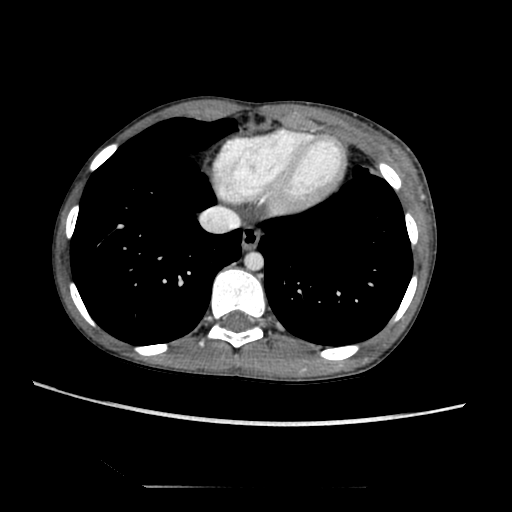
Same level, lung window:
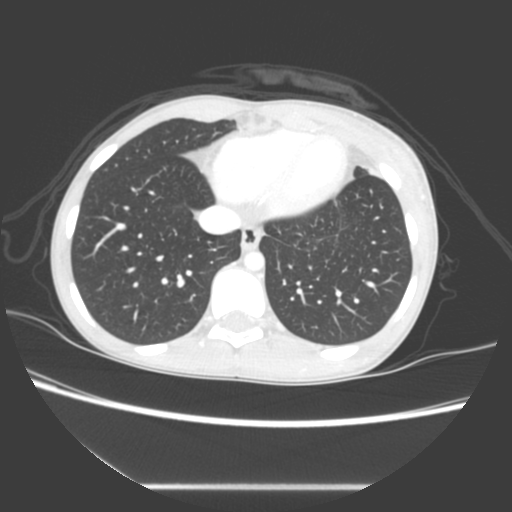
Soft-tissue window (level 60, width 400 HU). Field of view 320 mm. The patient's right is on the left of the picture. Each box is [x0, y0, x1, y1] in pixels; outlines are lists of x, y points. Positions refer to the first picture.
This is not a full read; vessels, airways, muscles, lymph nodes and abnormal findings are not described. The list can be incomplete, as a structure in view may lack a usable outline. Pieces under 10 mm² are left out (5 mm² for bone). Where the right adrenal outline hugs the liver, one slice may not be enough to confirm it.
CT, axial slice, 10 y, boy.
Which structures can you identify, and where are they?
| Organ or tissue | Where |
|---|---|
| Spinal canal | [225, 310, 250, 331] |
| Right lung | outline 171,118 190,118 199,122 234,121 232,131 206,147 184,155 207,179 215,199 213,204 195,211 193,217 210,234 240,230 241,253 213,276 207,306 191,330 161,343 137,345 109,333 90,314 72,275 70,245 80,201 92,174 131,138 with a hole 117,223 123,223 126,226 111,234 110,232 with a hole 178,274 184,279 180,288 177,286 |
| Left lung | outline 357,166 384,180 399,201 411,251 411,276 397,308 376,333 342,345 315,343 289,331 270,306 264,285 264,256 258,248 260,239 265,235 262,225 275,218 303,214 332,198 354,178 352,173 |
| Heart | outline 283,128 326,134 341,143 345,151 345,168 339,185 312,205 280,215 270,214 252,203 233,205 221,199 214,192 209,176 210,164 217,151 235,138 |
| Esophagus | [242, 225, 259, 250] |
| Skeleton | [66, 206, 77, 237]; outline 71,284 73,284 77,290 79,297 90,319 93,322 93,325 86,320 74,303 70,293; outline 112,145 115,146 115,150 97,167 91,169 91,164 95,158 105,148; [136, 344, 166, 355]; outline 215,325 235,333 244,332 257,327 262,331 262,336 258,339 246,342 236,347 224,339 212,338 208,336 210,330; [212, 270, 263, 318]; [321, 346, 357, 360]; outline 380,164 385,164 389,166 398,175 400,179 400,186 398,188 392,186 382,175 380,170; outline 414,277 416,279 416,289 413,297 402,316 397,320 395,318 396,314 406,293 406,290; [406, 214, 418, 243] |
| Outer skin contour | outline 197,96 249,102 300,100 336,106 379,124 399,138 416,157 428,185 435,215 435,262 423,302 409,330 369,370 347,379 303,384 155,371 112,357 92,343 67,314 54,280 52,246 56,219 70,188 92,157 136,119 164,104 |